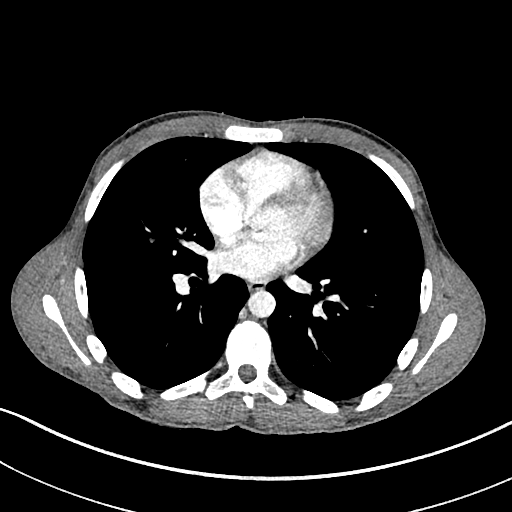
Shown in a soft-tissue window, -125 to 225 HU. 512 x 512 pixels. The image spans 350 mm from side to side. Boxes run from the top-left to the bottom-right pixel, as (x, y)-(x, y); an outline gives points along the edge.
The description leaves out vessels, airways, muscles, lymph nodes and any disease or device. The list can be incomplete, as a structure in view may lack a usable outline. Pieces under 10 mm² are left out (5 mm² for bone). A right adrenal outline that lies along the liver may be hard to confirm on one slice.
Pediatric CT, axial slice, 16 y, male, with contrast.
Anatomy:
Right lung: outline (186, 137) (230, 140) (250, 146) (249, 150) (214, 168) (197, 188) (199, 211) (213, 239) (213, 246) (208, 249) (193, 239) (184, 238) (185, 226) (182, 229) (176, 225) (173, 227) (179, 235) (176, 241) (205, 259) (207, 286) (229, 274) (243, 281) (247, 298) (237, 312) (221, 354) (208, 369) (169, 387) (151, 387) (125, 373) (96, 334) (88, 306) (82, 253) (90, 221) (110, 183) (122, 168) (159, 142) with a hole (192, 271) (204, 280) (191, 278) (190, 294) (180, 296) (175, 292) (171, 275) with a hole (200, 304) (202, 305) (202, 324) (197, 318); 128.6 cm². Heart: outline (259, 148) (283, 154) (314, 168) (329, 191) (334, 217) (327, 242) (302, 264) (273, 279) (248, 280) (233, 273) (220, 272) (212, 265) (215, 239) (200, 208) (200, 187) (220, 166); 63.6 cm². The spinal canal is at (238, 364)-(256, 381). Esophagus: (248, 281)-(265, 292). The left lung is at outline (272, 142) (332, 144) (361, 155) (394, 184) (417, 227) (423, 251) (423, 270) (415, 325) (389, 372) (378, 383) (353, 397) (329, 399) (305, 389) (290, 380) (276, 360) (268, 329) (276, 298) (267, 286) (280, 280) (299, 294) (310, 295) (313, 292) (312, 284) (297, 271) (330, 240) (336, 206) (320, 170) (271, 149) (269, 144) with a hole (322, 277) (328, 277) (330, 282) (320, 292) (319, 280) with a hole (330, 293) (338, 293) (348, 309) (337, 302) (326, 301) (322, 306) (328, 318) (315, 318) (311, 308) with a hole (308, 327) (316, 339) (317, 348) (307, 335); 118.8 cm². Bones: outline (45, 295) (49, 295) (54, 299) (63, 321) (63, 324) (69, 336) (80, 351) (89, 360) (90, 362) (88, 364) (84, 363) (76, 353) (68, 337) (61, 327) (46, 315) (42, 302) (42, 298); (74, 269)-(87, 316); outline (119, 162) (121, 162) (119, 168) (109, 181) (92, 215) (86, 220) (86, 207) (92, 192) (104, 175) (115, 164); (86, 335)-(105, 362); outline (115, 372) (123, 374) (136, 381) (139, 385) (139, 391) (142, 395) (140, 397) (134, 397) (122, 391) (114, 383) (112, 378) (112, 375); outline (205, 373) (206, 374) (203, 378) (205, 384) (202, 390) (175, 399) (168, 400) (161, 396) (162, 393) (170, 388) (187, 382); outline (244, 322) (257, 324) (268, 336) (270, 359) (267, 376) (285, 394) (286, 399) (282, 404) (274, 402) (261, 392) (232, 390) (213, 399) (209, 399) (206, 395) (206, 390) (211, 383) (228, 370) (229, 365) (226, 356) (228, 338) (234, 328) with a hole (244, 363) (253, 365) (257, 372) (256, 378) (247, 384) (237, 374) (237, 369); (226, 126)-(282, 141); (243, 395)-(253, 408); outline (304, 391) (311, 392) (332, 402) (336, 406) (337, 411) (333, 413) (327, 413) (310, 405) (304, 399); outline (385, 383) (390, 384) (391, 389) (389, 393) (380, 402) (367, 409) (357, 409) (366, 392); outline (371, 155) (383, 160) (399, 174) (410, 191) (413, 200) (413, 207) (410, 206) (401, 191) (386, 172) (370, 158); outline (411, 339) (417, 340) (417, 347) (409, 363) (404, 368) (401, 369) (399, 367) (398, 357) (405, 345); outline (451, 313) (455, 314) (457, 317) (456, 324) (452, 332) (433, 350) (420, 369) (416, 373) (413, 373) (412, 371) (415, 366) (431, 347) (444, 318); (420, 270)-(432, 312). Skin surface: outline (182, 110) (220, 112) (246, 120) (339, 120) (368, 130) (397, 149) (419, 178) (444, 246) (474, 285) (483, 305) (483, 335) (472, 358) (461, 371) (413, 405) (352, 431) (265, 435) (246, 429) (178, 429) (150, 423) (111, 405) (39, 360) (22, 339) (12, 316) (12, 288) (19, 272) (64, 227) (92, 166) (110, 143) (144, 120).